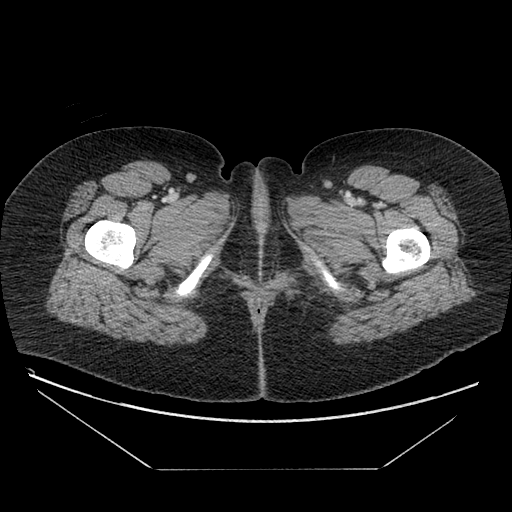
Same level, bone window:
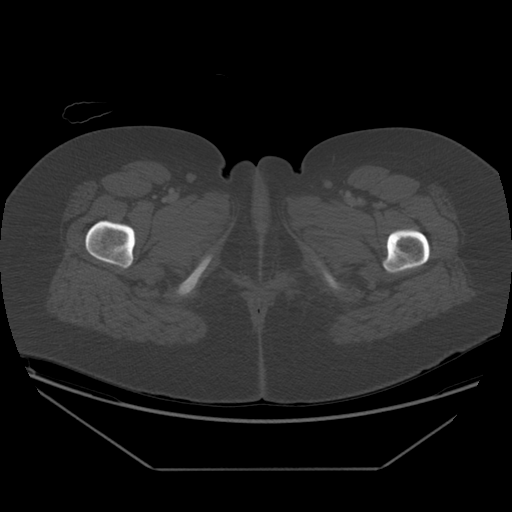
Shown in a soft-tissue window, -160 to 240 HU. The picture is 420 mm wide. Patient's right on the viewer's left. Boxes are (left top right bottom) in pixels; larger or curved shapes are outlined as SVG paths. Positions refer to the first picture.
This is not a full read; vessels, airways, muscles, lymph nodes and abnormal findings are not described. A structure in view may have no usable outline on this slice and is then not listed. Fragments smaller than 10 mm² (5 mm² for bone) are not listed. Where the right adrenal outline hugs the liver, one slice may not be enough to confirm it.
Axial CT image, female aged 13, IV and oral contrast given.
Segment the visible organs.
Right proximal femur: (85 220 134 267)
Left proximal femur: (383 230 429 272)
Other bones: outline M207 256L210 257V260L198 278L197 282L188 293L181 295L178 292L180 285Z; (323 271 337 288)
Skin surface: outline M125 126L172 128L199 136L218 150L229 168L268 157L298 166L314 147L326 140L378 128L424 130L460 144L495 171L509 216L510 290L499 328L477 345L454 353L409 379L364 395L319 403H277L263 399L198 403L133 391L64 365L25 355L14 338L1 289V220L8 198L34 165L55 148L90 132Z